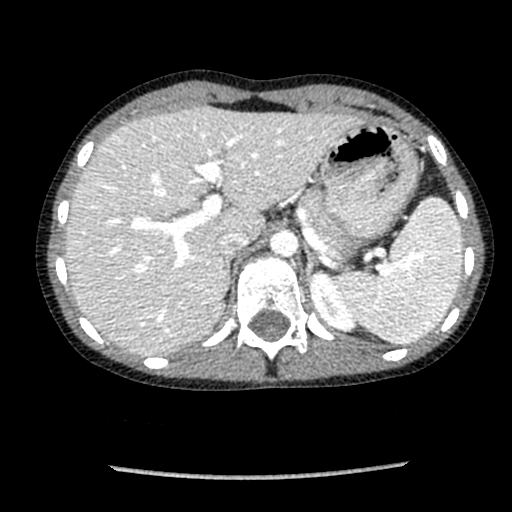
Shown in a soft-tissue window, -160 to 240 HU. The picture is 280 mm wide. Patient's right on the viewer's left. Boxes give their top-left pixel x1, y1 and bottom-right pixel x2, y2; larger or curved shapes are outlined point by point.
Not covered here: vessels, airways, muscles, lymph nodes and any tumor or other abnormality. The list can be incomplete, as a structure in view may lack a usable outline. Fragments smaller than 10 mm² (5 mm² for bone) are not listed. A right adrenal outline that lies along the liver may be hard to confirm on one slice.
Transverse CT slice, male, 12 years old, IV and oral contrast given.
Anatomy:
- Liver: outline [198, 107, 250, 113, 341, 114, 357, 117, 363, 123, 353, 125, 336, 137, 311, 174, 292, 193, 262, 209, 264, 225, 259, 236, 225, 258, 225, 303, 214, 329, 201, 340, 178, 351, 157, 355, 133, 353, 101, 334, 83, 313, 74, 296, 66, 257, 72, 200, 89, 162, 117, 130, 146, 118]; about 130.1 cm² on this slice
- Right adrenal gland: x1=226 y1=260 x2=230 y2=287
- Spinal canal: x1=252 y1=311 x2=287 y2=340
- Pancreas: outline [311, 186, 316, 186, 320, 189, 321, 204, 325, 213, 344, 232, 343, 244, 340, 248, 327, 241, 318, 232, 310, 215, 301, 202, 302, 196]; about 3.6 cm² on this slice
- Left adrenal gland: x1=304 y1=246 x2=317 y2=276
- Left kidney: outline [316, 272, 323, 272, 331, 279, 355, 322, 354, 327, 350, 331, 342, 331, 332, 327, 318, 312, 310, 293, 310, 279]; about 4.7 cm² on this slice
- Stomach: outline [369, 125, 387, 126, 404, 137, 417, 160, 418, 178, 400, 214, 386, 228, 367, 237, 358, 248, 350, 249, 344, 243, 345, 229, 326, 209, 321, 167, 326, 154, 340, 139, 357, 128]; about 25.7 cm² on this slice
- Spleen: outline [431, 197, 445, 201, 459, 224, 462, 241, 459, 281, 449, 307, 431, 331, 410, 343, 394, 343, 372, 333, 356, 319, 334, 278, 349, 272, 383, 274, 388, 267, 393, 242, 419, 203]; about 32.8 cm² on this slice
- Skeleton: x1=55 y1=257 x2=66 y2=284; x1=58 y1=200 x2=68 y2=223; x1=78 y1=142 x2=93 y2=166; x1=79 y1=317 x2=103 y2=343; x1=144 y1=357 x2=167 y2=368; outline [230, 318, 233, 319, 235, 325, 230, 329, 227, 335, 213, 345, 203, 345, 203, 343, 218, 332]; outline [270, 257, 284, 261, 292, 269, 303, 311, 308, 316, 315, 314, 318, 322, 332, 335, 332, 339, 315, 334, 306, 322, 306, 344, 303, 352, 296, 345, 288, 344, 270, 357, 260, 347, 251, 346, 243, 340, 238, 346, 241, 324, 236, 310, 240, 274, 248, 264] with a hole [262, 307, 277, 308, 290, 319, 289, 329, 277, 341, 264, 341, 247, 327, 250, 318]; x1=383 y1=349 x2=406 y2=360; x1=428 y1=136 x2=445 y2=164; x1=441 y1=308 x2=458 y2=331; x1=455 y1=191 x2=467 y2=218; x1=464 y1=247 x2=474 y2=274
- Outer skin contour: outline [191, 69, 216, 70, 248, 78, 316, 73, 348, 76, 398, 94, 417, 107, 441, 131, 475, 181, 493, 233, 493, 266, 485, 294, 471, 325, 449, 351, 418, 371, 370, 383, 340, 387, 192, 391, 156, 387, 120, 377, 94, 365, 74, 349, 48, 309, 36, 271, 36, 235, 48, 188, 79, 131, 104, 105, 146, 81]